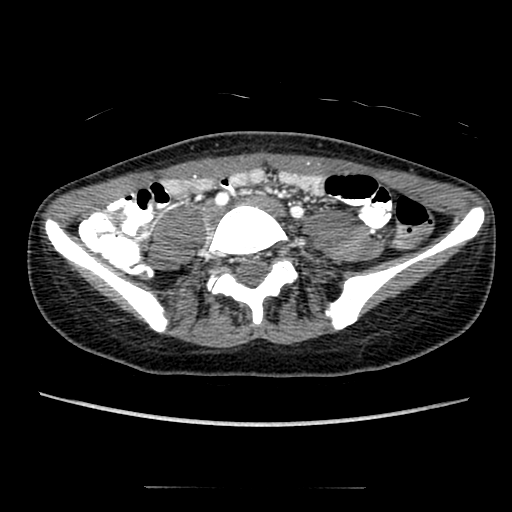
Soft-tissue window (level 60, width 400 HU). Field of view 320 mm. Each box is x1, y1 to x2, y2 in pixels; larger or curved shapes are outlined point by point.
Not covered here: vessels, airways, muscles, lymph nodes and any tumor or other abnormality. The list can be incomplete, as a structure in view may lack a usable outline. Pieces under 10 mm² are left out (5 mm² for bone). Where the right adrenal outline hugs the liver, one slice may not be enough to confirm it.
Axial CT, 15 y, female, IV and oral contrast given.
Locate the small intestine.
Outline [254, 168, 309, 176, 371, 175, 391, 196, 390, 218, 383, 225, 372, 227, 350, 205, 334, 203, 279, 181, 269, 181, 262, 186, 241, 185, 232, 193, 225, 188, 209, 189, 178, 200, 163, 180, 216, 178]; 19.5 cm².
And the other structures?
- Large intestine: outline [155, 181, 165, 186, 172, 202, 166, 207, 157, 208, 155, 217, 145, 228, 142, 259, 152, 269, 154, 276, 143, 279, 116, 269, 90, 251, 79, 234, 78, 224, 93, 212, 101, 211, 105, 204]; outline [396, 192, 405, 194, 424, 204, 435, 218, 435, 226, 432, 236, 420, 247, 413, 250, 397, 249, 389, 245, 398, 228, 394, 211, 394, 197]; 26.7 cm²
- Bones: outline [49, 220, 55, 222, 73, 242, 104, 267, 123, 280, 150, 293, 162, 308, 162, 314, 166, 320, 164, 329, 161, 331, 154, 329, 106, 281, 60, 253, 46, 232, 46, 223]; outline [285, 260, 292, 265, 296, 277, 291, 282, 285, 283, 277, 294, 268, 295, 263, 299, 261, 306, 262, 316, 258, 323, 253, 321, 252, 310, 246, 303, 239, 301, 230, 295, 220, 292, 214, 293, 208, 287, 208, 282, 212, 277, 229, 274, 243, 286, 251, 289, 256, 288, 271, 271, 274, 264]; outline [238, 206, 253, 206, 268, 215, 280, 227, 285, 239, 252, 253, 227, 253, 220, 255, 211, 252, 211, 236, 219, 222, 229, 211]; outline [474, 208, 480, 208, 483, 211, 483, 220, 472, 237, 411, 263, 370, 296, 352, 323, 340, 329, 333, 325, 332, 319, 326, 312, 341, 295, 344, 284, 349, 278, 385, 270, 418, 256, 440, 242]
- Skin surface: outline [239, 130, 301, 132, 337, 138, 416, 162, 476, 187, 493, 210, 495, 262, 489, 293, 475, 320, 460, 335, 421, 357, 380, 371, 336, 378, 160, 376, 96, 357, 67, 341, 38, 309, 28, 278, 28, 235, 42, 202, 61, 186, 123, 160, 196, 136]